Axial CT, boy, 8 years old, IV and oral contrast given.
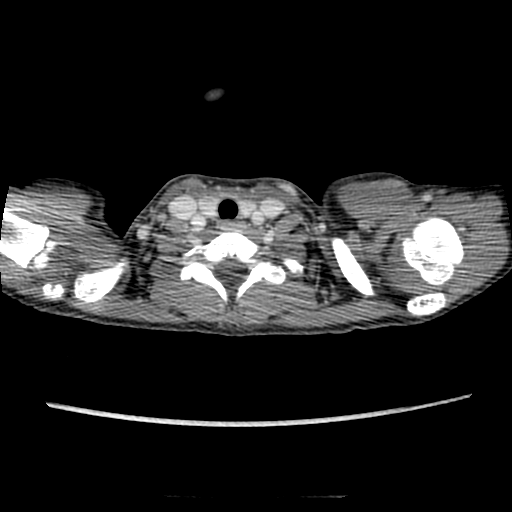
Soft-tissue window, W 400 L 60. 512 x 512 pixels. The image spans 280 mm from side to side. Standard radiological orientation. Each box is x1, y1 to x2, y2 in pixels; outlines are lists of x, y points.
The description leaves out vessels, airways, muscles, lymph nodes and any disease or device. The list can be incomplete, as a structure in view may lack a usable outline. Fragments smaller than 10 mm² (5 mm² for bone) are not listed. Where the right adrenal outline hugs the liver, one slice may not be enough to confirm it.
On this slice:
Spinal canal: x1=213 y1=259 x2=247 y2=287. Esophagus at x1=218 y1=220 x2=242 y2=231. Skeleton: x1=1 y1=211 x2=56 y2=267; x1=43 y1=284 x2=63 y2=297; x1=74 y1=268 x2=120 y2=302; outline [190, 261, 201, 263, 206, 266, 212, 275, 222, 285, 225, 291, 224, 299, 214, 288, 207, 284, 197, 281, 193, 276, 191, 276, 188, 279, 181, 278, 180, 276, 182, 269, 188, 264, 183, 262]; outline [234, 230, 240, 230, 241, 231, 239, 232, 243, 236, 257, 246, 256, 251, 250, 257, 255, 261, 243, 261, 235, 256, 231, 257, 229, 255, 226, 255, 218, 261, 212, 262, 201, 252, 196, 252, 188, 256, 185, 254, 196, 245, 205, 246, 209, 244, 214, 238, 220, 235, 219, 233, 229, 231, 231, 232]; outline [261, 262, 269, 263, 273, 266, 280, 267, 285, 273, 283, 281, 278, 284, 272, 283, 268, 282, 265, 277, 262, 276, 260, 280, 254, 282, 239, 296, 239, 288, 250, 274, 250, 267, 257, 265]; x1=285 y1=260 x2=302 y2=272; outline [335, 240, 342, 240, 349, 249, 350, 253, 355, 258, 355, 260, 365, 274, 370, 285, 371, 293, 362, 293, 353, 286, 345, 277, 335, 254]; outline [431, 218, 438, 218, 448, 222, 455, 230, 463, 247, 460, 262, 452, 264, 453, 271, 450, 277, 439, 284, 425, 280, 420, 272, 407, 261, 403, 250, 405, 241, 403, 238, 412, 238, 413, 231, 418, 224]; x1=407 y1=293 x2=445 y2=314. Outer skin contour: outline [368, 172, 390, 173, 424, 184, 488, 185, 496, 188, 510, 212, 510, 274, 429, 321, 314, 335, 227, 336, 104, 325, 34, 309, 1, 290, 1, 209, 11, 190, 24, 182, 61, 178, 86, 184, 102, 196, 109, 221, 115, 227, 123, 228, 166, 183, 183, 175, 272, 177, 317, 194, 336, 180].